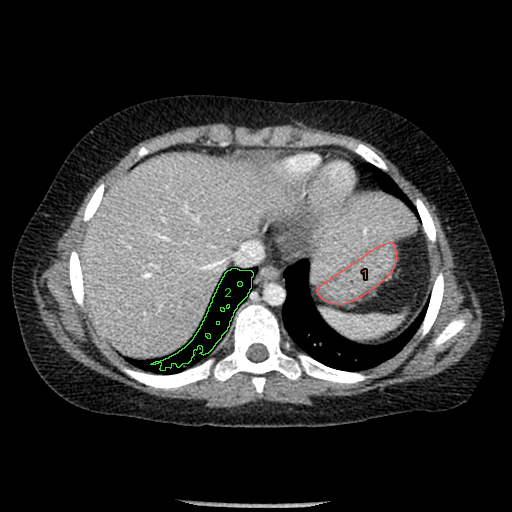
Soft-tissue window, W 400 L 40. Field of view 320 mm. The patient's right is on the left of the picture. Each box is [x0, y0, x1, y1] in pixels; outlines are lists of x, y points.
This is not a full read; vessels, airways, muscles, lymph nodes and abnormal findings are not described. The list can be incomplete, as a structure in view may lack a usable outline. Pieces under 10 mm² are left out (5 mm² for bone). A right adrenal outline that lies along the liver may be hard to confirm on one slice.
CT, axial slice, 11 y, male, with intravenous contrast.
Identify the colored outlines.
1: stomach
2: right lung
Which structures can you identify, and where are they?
Spinal canal: [248, 345, 266, 360]. The right lung is at outline 231,268 251,270 253,272 251,288 247,296 237,306 227,330 213,348 203,355 199,353 202,351 202,347 199,345 193,351 194,355 191,360 179,367 172,363 170,368 166,367 165,370 160,370 160,362 150,364 176,353 193,338 206,315 218,284 224,273. Left lung at outline 303,260 307,263 307,292 311,303 325,324 342,338 360,346 380,346 401,336 415,322 418,323 416,329 390,357 361,369 333,367 313,357 294,340 284,324 282,315 288,296 284,273 with a hole 316,339 323,342 321,347 311,344; outline 375,169 381,171 388,176 401,191 402,196 398,196 389,191 386,191 378,182 374,172. The heart is at outline 297,152 328,154 350,164 355,175 355,184 350,195 324,211 312,207 304,197 304,191 276,169 276,164 281,158. Esophagus: [259, 266, 279, 281]. Liver: outline 167,153 245,156 256,160 294,186 299,195 299,207 292,216 270,222 235,247 201,321 182,346 161,356 139,358 113,347 94,322 85,294 83,249 92,219 108,192 142,162; outline 366,191 383,192 400,201 413,215 417,228 410,234 370,247 323,281 313,282 310,278 311,247 318,228 335,209 356,194. Spleen at outline 319,306 328,306 336,310 351,313 381,312 395,315 404,309 405,315 396,327 386,333 370,339 352,340 340,334 326,321 318,309. Stomach: outline 389,242 394,244 396,250 395,264 388,276 374,288 357,299 341,304 325,301 318,295 316,289 324,282 377,246. The bones are at [69, 253, 83, 302]; outline 100,186 103,186 101,200 92,215 85,219 84,213 86,207 94,193; outline 208,361 210,361 210,374 206,379 198,379 174,388 154,387 136,379 131,374 131,372 136,372 157,376 169,376 196,368; [139, 148, 147, 154]; outline 252,305 262,307 274,318 279,337 277,346 285,356 295,361 299,369 297,377 290,378 277,369 264,372 237,371 223,380 215,376 218,363 234,352 236,321 239,314 with a hole 253,342 260,342 268,349 269,357 265,361 252,363 246,358 245,352; [252, 378, 265, 391]; outline 301,356 306,356 335,370 357,374 361,378 358,381 351,383 343,383 315,377 306,370 302,363; outline 359,145 362,145 371,150 384,163 385,167 380,167 374,164 358,153 356,149; outline 417,201 420,201 423,204 433,222 435,228 435,237 433,239 431,239 428,236 424,229 422,219 416,204; outline 439,276 441,276 443,280 443,294 441,303 433,323 429,329 426,332 424,332 424,321 430,303 432,290; outline 455,321 461,322 463,324 462,327 453,335 438,344 436,340 448,325. Skin surface: outline 190,94 281,102 365,102 409,120 441,149 456,171 477,218 493,259 503,300 503,317 493,349 465,400 441,411 411,411 322,427 194,426 89,411 68,402 45,383 24,346 12,297 12,263 24,229 68,154 94,126 128,106 156,98.